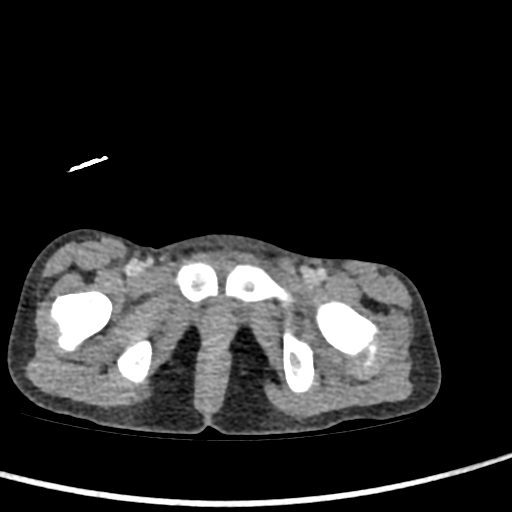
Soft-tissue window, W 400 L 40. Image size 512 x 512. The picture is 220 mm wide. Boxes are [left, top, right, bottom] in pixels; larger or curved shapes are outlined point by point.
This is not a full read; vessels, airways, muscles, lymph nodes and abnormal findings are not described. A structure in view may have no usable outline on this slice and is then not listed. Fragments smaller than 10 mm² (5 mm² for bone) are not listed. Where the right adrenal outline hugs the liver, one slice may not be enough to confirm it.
Pediatric CT, axial slice, girl, 3 years old, contrast given.
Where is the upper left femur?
At [317, 302, 377, 354]; [364, 345, 375, 366].
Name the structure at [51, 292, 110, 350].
Upper right femur.
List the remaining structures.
- Bladder: [206, 296, 235, 313]
- Rectum: [206, 337, 224, 361]
- Remaining bones: [118, 341, 151, 382]; [177, 263, 217, 301]; [226, 266, 288, 301]; [283, 333, 314, 392]
- Body surface (skin): outline 84,229 107,232 147,245 168,244 202,235 232,234 256,238 303,254 364,260 391,267 413,284 425,306 439,359 436,393 422,409 398,421 359,421 318,431 281,435 131,431 42,409 20,391 10,374 6,360 10,331 25,278 35,259 58,237